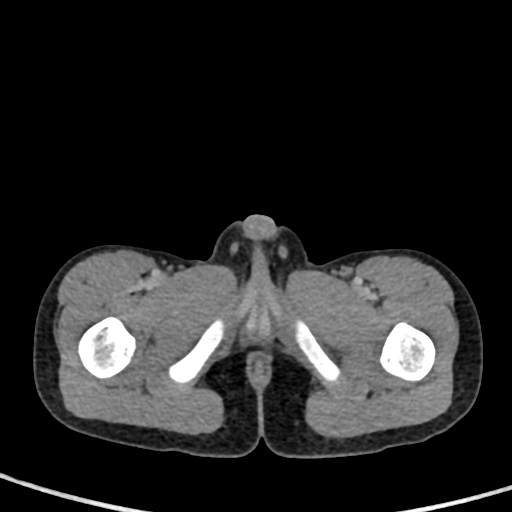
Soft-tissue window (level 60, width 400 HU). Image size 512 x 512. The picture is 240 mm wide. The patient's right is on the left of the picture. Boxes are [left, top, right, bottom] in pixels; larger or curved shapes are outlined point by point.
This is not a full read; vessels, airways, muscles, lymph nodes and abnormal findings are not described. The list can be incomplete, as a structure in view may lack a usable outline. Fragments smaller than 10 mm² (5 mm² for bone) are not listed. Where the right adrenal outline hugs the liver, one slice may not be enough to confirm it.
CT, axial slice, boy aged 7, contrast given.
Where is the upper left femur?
Outline 399,323 406,324 425,334 431,340 434,347 434,359 429,370 416,380 404,379 391,373 380,363 384,344 393,328.
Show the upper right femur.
Outline 108,317 113,317 120,321 127,332 134,338 135,346 131,359 127,364 112,375 99,377 89,371 84,365 79,354 79,343 87,330.
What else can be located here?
- Remaining bones: outline 216,321 219,321 222,326 221,337 199,370 192,378 187,381 179,382 173,379 170,376 170,368 184,358 196,346 205,332; outline 299,322 303,323 307,327 322,351 337,368 339,372 335,379 327,379 317,369 301,347 297,336
- Body surface (skin): outline 251,216 263,216 285,226 319,260 366,250 400,248 425,253 448,267 469,293 481,328 481,381 468,411 451,427 420,443 365,455 324,459 288,458 265,450 231,458 153,451 90,437 57,420 44,405 36,388 33,339 40,302 59,269 78,253 103,245 137,246 198,257 205,254 230,225